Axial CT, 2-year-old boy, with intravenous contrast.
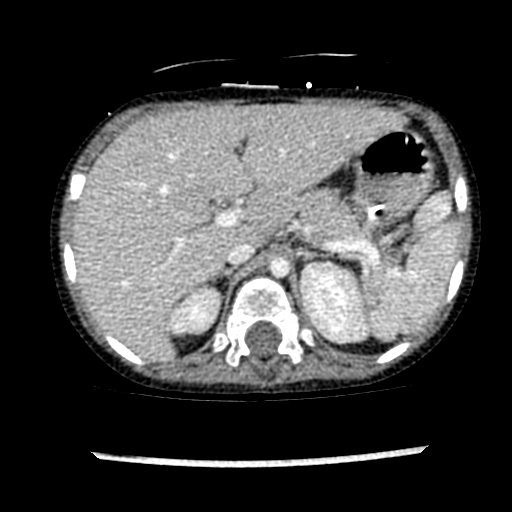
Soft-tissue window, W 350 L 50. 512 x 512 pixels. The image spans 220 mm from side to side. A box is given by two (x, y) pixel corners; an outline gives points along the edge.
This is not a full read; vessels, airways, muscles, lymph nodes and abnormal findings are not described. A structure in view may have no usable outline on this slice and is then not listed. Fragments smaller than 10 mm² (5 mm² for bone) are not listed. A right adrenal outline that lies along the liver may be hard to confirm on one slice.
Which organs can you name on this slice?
Liver, right kidney, right adrenal gland, spinal canal, left adrenal gland, left kidney, pancreas, stomach and spleen.
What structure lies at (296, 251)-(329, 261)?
Left adrenal gland.
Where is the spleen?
Outline (441, 191) (450, 191) (452, 201) (451, 211) (442, 221) (445, 224) (453, 221) (460, 223) (443, 296) (417, 330) (397, 332) (388, 341) (379, 339) (372, 334) (370, 313) (383, 297) (393, 276) (408, 269) (406, 262) (410, 250) (422, 235) (413, 228) (414, 217) (428, 198).
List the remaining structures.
- Liver: outline (262, 105) (372, 108) (400, 114) (407, 121) (401, 127) (383, 129) (353, 155) (299, 192) (284, 221) (260, 246) (239, 243) (232, 247) (220, 273) (194, 287) (171, 309) (167, 331) (175, 346) (175, 356) (163, 360) (144, 359) (114, 337) (98, 319) (78, 270) (75, 212) (90, 169) (122, 132) (150, 114) (188, 108)
- Right kidney: (168, 285)-(222, 335)
- Right adrenal gland: (223, 266)-(237, 275)
- Spinal canal: (245, 323)-(280, 355)
- Left kidney: outline (315, 260) (329, 260) (347, 266) (355, 274) (363, 293) (370, 324) (370, 333) (366, 339) (349, 344) (329, 341) (312, 326) (304, 314) (299, 293) (300, 271) (304, 265)
- Pancreas: (300, 187)-(364, 240); (366, 270)-(383, 308)
- Stomach: outline (387, 129) (410, 130) (419, 135) (431, 155) (432, 176) (424, 196) (410, 211) (389, 225) (378, 228) (364, 218) (356, 204) (355, 174) (359, 153)
- Bones: (64, 245)-(76, 280); (70, 174)-(85, 199); outline (107, 336) (115, 339) (126, 347) (139, 358) (141, 363) (133, 362) (117, 352) (109, 343); outline (252, 280) (268, 280) (283, 290) (290, 312) (297, 318) (296, 341) (301, 349) (299, 361) (294, 362) (289, 354) (278, 351) (282, 341) (281, 330) (267, 319) (258, 319) (246, 328) (244, 342) (249, 353) (241, 354) (236, 365) (227, 361) (228, 352) (232, 347) (229, 338) (222, 349) (217, 351) (215, 349) (216, 335) (219, 333) (226, 337) (228, 335) (228, 320) (233, 313) (238, 294); (301, 330)-(312, 344); (378, 343)-(408, 362); (447, 262)-(462, 299); (455, 178)-(466, 210)
- Skin surface: outline (234, 82) (353, 87) (398, 93) (436, 109) (457, 133) (473, 167) (479, 191) (481, 233) (477, 268) (467, 300) (451, 328) (425, 356) (404, 371) (371, 385) (313, 393) (200, 395) (161, 391) (133, 383) (115, 372) (90, 349) (70, 322) (54, 280) (49, 230) (56, 188) (75, 150) (102, 118) (131, 98) (156, 91)